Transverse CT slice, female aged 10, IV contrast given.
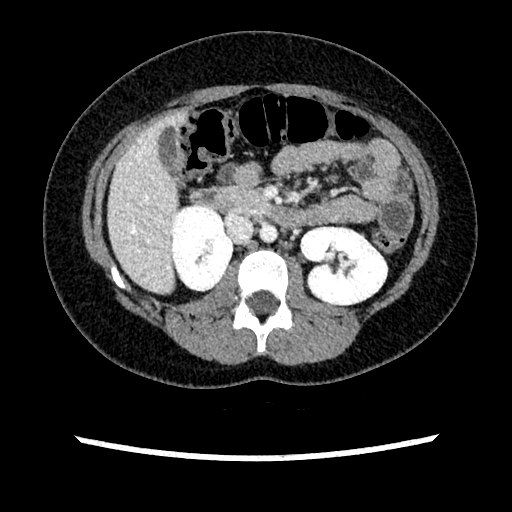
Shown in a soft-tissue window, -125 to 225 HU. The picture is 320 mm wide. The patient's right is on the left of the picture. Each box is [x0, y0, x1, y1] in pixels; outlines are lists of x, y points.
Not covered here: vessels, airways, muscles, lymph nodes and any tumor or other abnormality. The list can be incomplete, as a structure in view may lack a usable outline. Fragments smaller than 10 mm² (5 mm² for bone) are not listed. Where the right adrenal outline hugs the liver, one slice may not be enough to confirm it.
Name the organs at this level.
Liver, gallbladder, right kidney, large intestine, duodenum, small intestine, pancreas, spinal canal and left kidney.
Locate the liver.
Outline 181,110 187,113 185,120 181,124 165,124 155,140 158,163 175,186 178,198 169,229 175,286 172,292 162,295 136,284 118,262 108,235 108,197 116,165 131,141 153,121.
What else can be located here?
- Gallbladder: outline 168,124 174,126 178,135 180,177 179,182 177,183 169,176 163,168 158,159 157,154 157,138 162,129
- Right kidney: outline 192,205 214,210 220,216 224,231 232,245 231,257 225,271 217,283 207,291 197,291 183,284 176,273 171,255 170,242 174,219 180,209
- Large intestine: outline 264,92 298,94 353,111 371,123 372,131 356,141 331,136 302,143 278,143 259,149 236,139 225,163 215,162 208,175 183,182 178,127 186,121 190,111 216,106 233,116 246,98; outline 378,227 395,237 407,237 407,239 401,246 390,253 386,253 371,240 372,231
- Duodenum: outline 212,186 229,186 224,195 225,201 229,206 228,210 225,213 221,213 212,207 206,205 194,204 190,201 188,195 191,191 199,188; outline 274,205 284,205 303,210 307,216 307,222 304,225 297,228 287,228 280,225 267,217 267,215 272,210 272,206
- Small intestine: outline 246,161 256,161 263,167 265,176 259,184 253,187 249,187 237,184 226,184 218,179 217,171 221,166 229,163 242,163; outline 374,137 382,137 396,148 413,185 414,216 410,232 396,235 374,220 359,225 308,225 309,217 305,210 308,206 357,194 360,184 337,159 278,176 271,169 275,155 287,145 324,140 357,143
- Pancreas: outline 232,186 250,188 258,191 271,204 270,210 265,214 251,214 235,209 226,200 226,193
- Spinal canal: outline 262,289 266,289 273,292 278,297 279,304 274,311 265,315 258,315 251,311 246,301 246,298 252,292
- Left kidney: outline 319,227 349,228 381,255 388,272 384,283 374,294 348,305 329,303 312,294 307,278 311,269 319,263 304,255 300,243 305,233
- Skeleton: [112, 267, 124, 287]; outline 262,250 277,254 285,263 287,285 284,296 292,324 287,329 283,327 273,328 265,338 264,349 258,351 258,339 254,331 243,326 235,328 233,325 236,309 243,299 242,289 238,282 240,265 251,253 with a hole 260,288 269,289 281,301 277,312 263,325 259,324 243,302 246,295
- Outer skin contour: outline 243,30 312,36 349,48 377,63 436,116 457,147 469,176 477,217 477,244 471,273 455,306 415,347 396,359 347,379 318,385 257,380 227,387 194,389 138,375 108,359 81,333 60,302 48,273 42,234 46,184 58,150 78,118 108,87 144,61 192,40